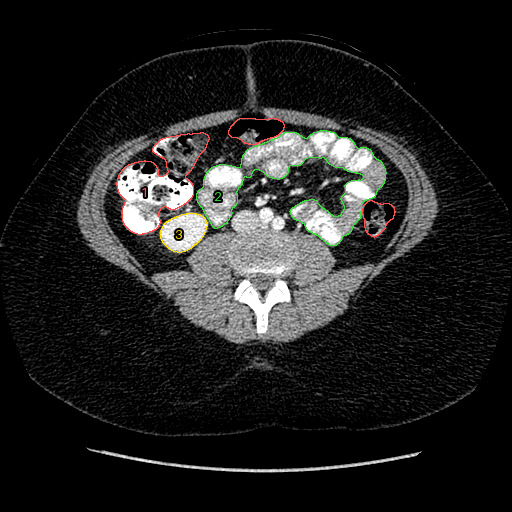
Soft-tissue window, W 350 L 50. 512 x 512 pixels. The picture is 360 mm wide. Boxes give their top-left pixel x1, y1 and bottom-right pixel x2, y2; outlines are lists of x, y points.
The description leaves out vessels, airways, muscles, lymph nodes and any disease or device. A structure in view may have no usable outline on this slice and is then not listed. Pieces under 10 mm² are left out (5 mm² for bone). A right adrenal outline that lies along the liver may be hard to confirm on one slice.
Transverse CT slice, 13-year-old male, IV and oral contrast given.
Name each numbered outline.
1: large intestine
2: small intestine
3: right kidney
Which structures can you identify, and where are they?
Small intestine: outline [320, 130, 350, 138, 358, 148, 370, 149, 386, 172, 384, 183, 374, 197, 361, 204, 360, 218, 339, 243, 329, 245, 308, 231, 289, 211, 309, 199, 317, 200, 334, 216, 343, 210, 340, 198, 345, 192, 344, 185, 363, 176, 335, 167, 323, 157, 308, 157, 300, 165, 290, 165, 287, 174, 279, 179, 255, 169, 250, 177, 243, 178, 236, 192, 237, 203, 227, 222, 217, 228, 211, 225, 196, 199, 196, 193, 203, 186, 204, 176, 211, 167, 219, 164, 239, 167, 247, 149, 284, 132, 296, 132, 306, 138]
Large intestine: outline [200, 132, 207, 134, 209, 139, 185, 176, 193, 185, 192, 197, 175, 209, 162, 207, 158, 213, 160, 223, 156, 229, 142, 234, 130, 231, 122, 221, 121, 212, 125, 200, 116, 185, 121, 170, 128, 164, 145, 160, 153, 162, 158, 174, 162, 176, 168, 171, 166, 162, 152, 151, 153, 146, 165, 137]; x1=228 y1=118 x2=284 y2=144; x1=362 y1=200 x2=395 y2=237
Right kidney: x1=160 y1=213 x2=207 y2=252
Bones: outline [244, 280, 247, 280, 250, 283, 250, 285, 258, 294, 258, 299, 262, 304, 265, 302, 267, 294, 278, 280, 281, 280, 285, 283, 289, 292, 288, 301, 284, 300, 276, 302, 270, 308, 267, 313, 267, 327, 265, 331, 261, 333, 258, 332, 256, 325, 257, 316, 253, 309, 248, 304, 241, 302, 235, 297, 237, 288]; x1=248 y1=266 x2=284 y2=273
Skin surface: outline [273, 39, 322, 42, 357, 54, 383, 68, 449, 133, 501, 197, 510, 217, 510, 294, 495, 344, 479, 379, 462, 401, 437, 415, 403, 427, 365, 433, 325, 428, 301, 431, 266, 427, 229, 437, 166, 439, 116, 429, 78, 413, 48, 395, 30, 375, 22, 359, 1, 294, 1, 229, 40, 168, 80, 116, 99, 93, 122, 74, 178, 50]